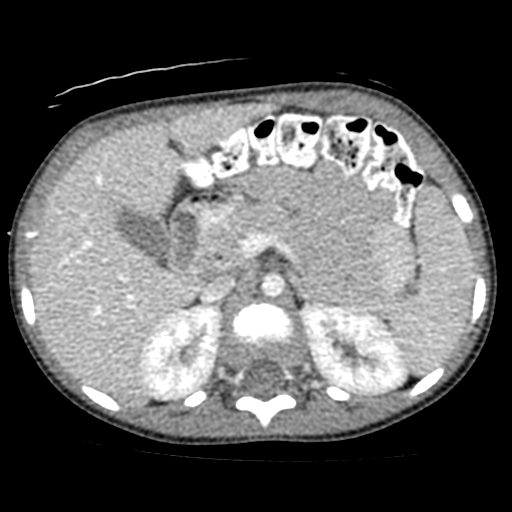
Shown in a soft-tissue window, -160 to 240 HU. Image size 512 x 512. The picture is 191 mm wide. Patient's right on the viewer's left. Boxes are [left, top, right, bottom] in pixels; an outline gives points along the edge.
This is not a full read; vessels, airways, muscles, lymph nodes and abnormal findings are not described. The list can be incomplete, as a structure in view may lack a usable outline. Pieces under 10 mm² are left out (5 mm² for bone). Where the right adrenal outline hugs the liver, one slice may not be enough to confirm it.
CT, axial slice, boy, 2 years old, IV and oral contrast given.
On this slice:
Liver: outline 238,103 273,103 281,107 241,125 194,155 184,157 180,161 177,184 165,215 128,205 118,207 111,215 111,230 136,252 174,274 205,279 191,302 167,309 144,333 139,344 136,372 149,400 139,407 124,407 111,395 66,372 40,335 29,286 29,259 42,204 64,171 98,138 130,126. Gallbladder at outline 122,208 132,208 152,213 163,219 170,242 169,251 165,257 160,259 147,257 114,230 112,224 113,217 115,213. Right kidney at outline 196,304 215,306 221,313 220,338 213,369 204,384 193,393 174,400 154,399 140,380 139,358 144,339 161,317 173,310 188,309. Duodenum: outline 195,191 223,192 235,197 238,204 234,209 216,218 207,227 198,251 197,271 193,274 179,274 167,266 167,259 171,251 169,220 177,203. Large intestine: outline 276,113 364,115 392,126 405,140 428,178 416,192 409,227 393,222 396,196 390,189 378,186 374,191 368,191 360,173 346,178 335,162 324,157 309,169 258,165 201,188 193,188 187,183 182,175 183,160 198,155 239,128. Pancreas at outline 251,203 268,203 284,209 293,221 292,234 279,238 260,231 250,232 239,242 239,250 245,260 239,273 222,276 202,274 199,267 200,252 211,225 227,214; outline 310,261 321,264 349,288 363,296 384,301 399,300 400,302 390,314 380,315 360,305 339,303 324,299 314,291 308,279 307,264. Small intestine: outline 322,159 335,164 346,180 360,175 367,192 372,194 383,188 393,195 391,224 410,230 417,264 414,281 404,296 380,298 368,295 349,285 317,259 300,259 286,242 296,233 296,221 289,209 272,201 240,200 235,194 217,187 218,183 256,167 311,171. Spinal canal: outline 258,358 271,358 276,360 281,364 285,372 286,382 284,388 279,394 269,399 260,399 249,395 244,390 242,385 242,377 246,366. The left kidney is at outline 311,303 354,306 379,316 403,349 409,367 405,380 391,391 378,395 355,394 325,380 312,361 300,315 300,308. Spleen: outline 428,185 442,191 465,231 473,259 474,279 468,316 453,351 436,369 415,375 389,320 416,284 420,259 414,210 418,193. Bones: [21, 288, 34, 323]; [27, 232, 35, 237]; [82, 386, 118, 410]; [184, 391, 205, 406]; outline 261,303 273,305 282,310 289,320 289,324 287,326 291,329 289,334 280,339 275,337 259,337 255,341 247,341 247,336 244,337 237,335 234,331 234,318 243,308 252,304 258,305; outline 282,394 290,396 295,401 295,405 290,408 280,409 269,419 269,421 265,425 262,424 259,418 253,412 245,409 239,409 236,406 236,402 244,396 250,396 263,402 267,402; [327, 386, 348, 400]; [410, 368, 443, 395]; [452, 194, 472, 221]; [472, 277, 485, 320]. Skin surface: outline 297,81 350,82 395,97 436,131 466,171 489,223 496,265 493,316 485,342 473,364 456,385 427,407 379,431 342,441 183,446 134,435 87,413 65,397 42,372 22,338 12,309 7,278 7,246 16,207 30,178 71,127 102,110 164,96.